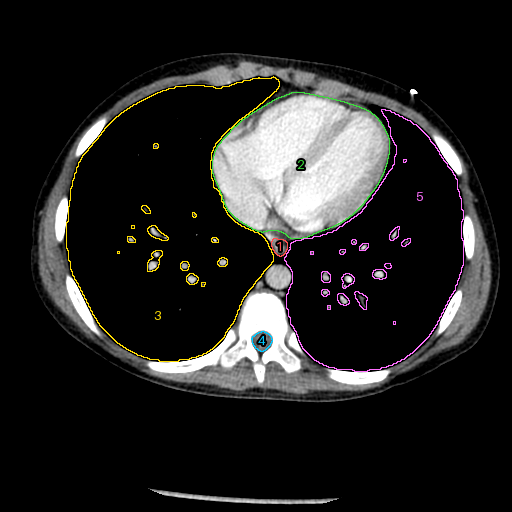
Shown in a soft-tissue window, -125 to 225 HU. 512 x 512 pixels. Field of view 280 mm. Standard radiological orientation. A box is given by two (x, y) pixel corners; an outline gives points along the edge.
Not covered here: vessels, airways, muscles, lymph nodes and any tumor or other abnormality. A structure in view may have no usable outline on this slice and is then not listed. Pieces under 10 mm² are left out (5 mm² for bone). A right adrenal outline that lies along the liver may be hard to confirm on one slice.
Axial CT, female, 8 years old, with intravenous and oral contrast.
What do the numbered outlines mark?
1: esophagus
2: heart
3: right lung
4: spinal canal
5: left lung
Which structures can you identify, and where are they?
| Organ or tissue | Where |
|---|---|
| Spinal canal | (251, 331)-(272, 351) |
| Right lung | outline (273, 76) (279, 81) (276, 91) (221, 137) (213, 148) (210, 161) (213, 186) (219, 191) (227, 213) (242, 226) (265, 238) (273, 261) (243, 298) (233, 323) (212, 349) (178, 361) (159, 361) (137, 355) (117, 343) (99, 325) (70, 269) (66, 222) (70, 188) (78, 162) (116, 116) (157, 92) (186, 85) (220, 88) (243, 80) with a hole (152, 225) (168, 238) (162, 240) (152, 236) (147, 230) with a hole (156, 250) (162, 252) (158, 266) (148, 271) (147, 263) with a hole (190, 273) (198, 278) (193, 284) (186, 280) |
| Left lung | outline (381, 109) (390, 110) (416, 124) (455, 175) (463, 210) (463, 265) (455, 290) (437, 324) (412, 353) (380, 369) (336, 369) (314, 360) (302, 348) (290, 324) (286, 294) (292, 282) (292, 272) (284, 257) (291, 242) (331, 232) (359, 213) (392, 167) (396, 146) with a hole (376, 269) (382, 269) (386, 276) (375, 278) (372, 273) with a hole (323, 271) (330, 275) (328, 282) (321, 279) with a hole (346, 273) (354, 280) (344, 288) (341, 278) with a hole (356, 291) (367, 298) (365, 309) (355, 297) with a hole (339, 293) (348, 299) (347, 304) (338, 301) |
| Heart | outline (291, 92) (328, 97) (364, 108) (378, 118) (389, 138) (384, 172) (364, 203) (342, 222) (302, 238) (290, 238) (277, 230) (257, 231) (239, 221) (227, 210) (212, 173) (214, 151) (230, 130) (252, 112) |
| Esophagus | (271, 238)-(287, 256) |
| Bones | (55, 199)-(67, 239); outline (68, 278) (70, 278) (75, 283) (91, 316) (92, 323) (96, 331) (91, 329) (86, 324) (75, 308) (66, 286) (66, 281); outline (101, 120) (103, 120) (104, 123) (99, 133) (81, 153) (77, 154) (76, 151) (82, 138) (95, 124); outline (261, 293) (274, 295) (283, 307) (287, 325) (283, 343) (299, 361) (297, 369) (287, 371) (275, 360) (264, 363) (262, 356) (271, 347) (273, 338) (263, 329) (250, 337) (257, 355) (254, 361) (244, 355) (235, 357) (232, 365) (224, 366) (220, 356) (214, 364) (189, 372) (162, 372) (151, 367) (153, 362) (183, 362) (199, 358) (215, 349) (232, 331) (235, 338) (224, 350) (226, 353) (240, 339) (239, 327) (246, 302) (251, 296); (254, 364)-(264, 382); (289, 333)-(299, 349); (332, 371)-(386, 384); outline (436, 136) (443, 140) (456, 155) (461, 166) (461, 171) (459, 173) (457, 173) (453, 169) (442, 154) (435, 140); outline (457, 292) (460, 292) (461, 294) (460, 304) (448, 325) (442, 331) (439, 332) (440, 322) (446, 308) (453, 296); (463, 217)-(474, 257) |
| Skin surface | outline (216, 53) (293, 58) (366, 72) (412, 93) (450, 127) (478, 176) (491, 213) (499, 252) (499, 283) (493, 310) (483, 333) (469, 349) (416, 379) (356, 399) (327, 402) (240, 399) (190, 393) (137, 377) (81, 344) (56, 322) (36, 291) (30, 265) (34, 207) (54, 161) (81, 122) (126, 82) (168, 62) |